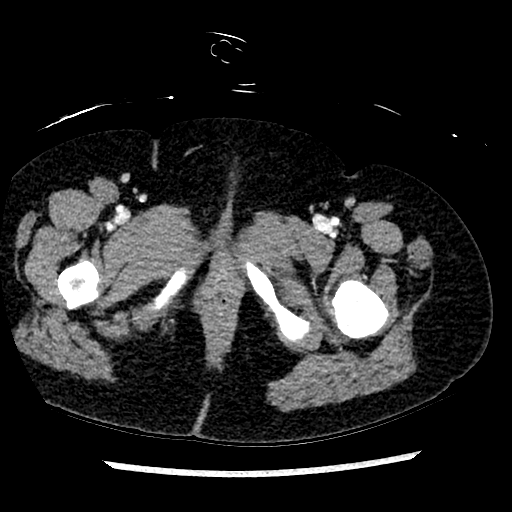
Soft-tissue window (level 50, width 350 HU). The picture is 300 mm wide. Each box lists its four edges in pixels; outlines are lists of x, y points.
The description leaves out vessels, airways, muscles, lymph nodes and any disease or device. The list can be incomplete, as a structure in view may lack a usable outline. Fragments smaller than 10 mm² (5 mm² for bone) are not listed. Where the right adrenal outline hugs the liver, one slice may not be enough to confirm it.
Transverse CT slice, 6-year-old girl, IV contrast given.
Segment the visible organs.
Right proximal femur: outline (84, 261) (89, 261) (97, 270) (97, 296) (91, 301) (82, 303) (72, 308) (68, 308) (67, 301) (58, 287) (58, 276) (67, 268)
Left proximal femur: outline (348, 279) (353, 279) (363, 284) (378, 295) (388, 312) (386, 320) (377, 330) (357, 338) (345, 334) (337, 326) (333, 305) (334, 294) (339, 286)
Other bones: outline (177, 271) (183, 271) (185, 279) (180, 286) (167, 298) (167, 300) (160, 307) (157, 308) (155, 306) (156, 298) (160, 295) (172, 276); outline (248, 262) (255, 266) (269, 280) (278, 303) (308, 323) (308, 330) (300, 338) (292, 340) (283, 334) (274, 311) (252, 285) (247, 273) (248, 271) (246, 264)
Outer skin contour: outline (209, 117) (262, 120) (304, 132) (326, 145) (351, 168) (374, 164) (390, 166) (417, 178) (439, 194) (460, 217) (477, 244) (491, 288) (493, 312) (489, 339) (471, 368) (441, 394) (408, 411) (350, 431) (285, 443) (236, 444) (157, 435) (99, 423) (51, 404) (38, 389) (24, 363) (1, 298) (1, 213) (14, 177) (42, 152) (78, 136) (115, 129) (158, 132) (181, 121)